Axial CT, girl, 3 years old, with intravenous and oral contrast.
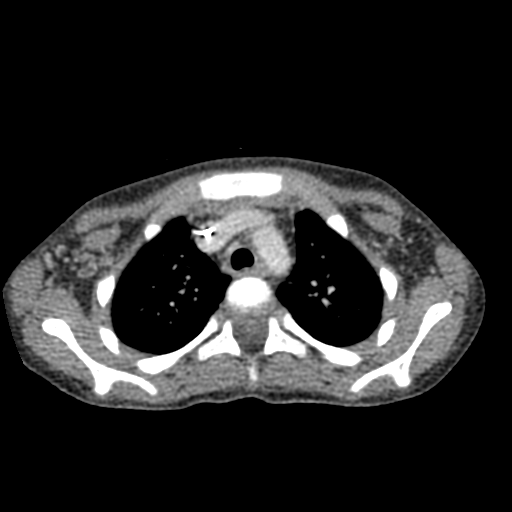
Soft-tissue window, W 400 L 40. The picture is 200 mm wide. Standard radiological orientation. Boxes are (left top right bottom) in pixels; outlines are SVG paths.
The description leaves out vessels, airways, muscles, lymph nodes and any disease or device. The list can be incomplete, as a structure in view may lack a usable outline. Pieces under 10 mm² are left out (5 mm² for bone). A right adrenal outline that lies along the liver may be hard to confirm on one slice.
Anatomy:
- Right lung: outline M177 218H182L187 225V238L229 279L223 297L201 330L180 347L155 353L129 345L119 337L112 315L114 297L130 263Z
- Spinal canal: outline M247 320L259 321L264 329L263 341L258 347L253 349L244 348L236 338L235 332L237 326Z
- Esophagus: (248 260 271 276)
- Left lung: outline M306 210L317 215L354 248L379 282V319L367 336L353 343L334 345L317 339L298 323L277 295L282 284L292 283L289 277L297 260L295 221L296 216Z with a hole M330 284L336 290L330 297L332 304L325 308L319 299Z
- Skeleton: outline M48 318L63 320L68 325L76 343L92 360L108 368L140 377L150 383L156 392L152 394L136 383L116 379L110 384L106 392L102 394L98 393L95 390V378L86 364L62 339L46 332L43 329L42 324Z; (97 276 114 305); (100 328 118 354); outline M213 318L217 324L216 329L192 348L182 354L170 366L156 373L146 372L140 368L138 363L143 359L169 354L183 348L197 337Z; (145 224 159 237); outline M227 321L230 324L232 337L235 340L239 351L237 353L223 351L217 354L210 355L204 359H201L198 356L199 349L218 336L222 332L223 325Z; outline M239 173L275 174L281 177V186L276 192L263 196L245 194L235 195L224 199L203 196L200 182L217 175Z; outline M248 277L258 278L265 283L269 290L267 298L256 305L244 306L241 304L237 305L235 303H232L228 298L229 288L234 282L242 278Z; (250 368 256 379); outline M272 318L276 320L279 328L285 334L304 346L305 352L303 355L285 350H275L269 353L265 351V343L269 335V323L270 319Z; outline M286 314H288L292 320L313 339L323 344L352 352L358 357V360L352 365L337 364L330 361L326 355L317 347L295 334L284 325L283 319Z; (328 214 347 235); outline M444 302H448L451 305V309L428 330L415 349L408 366L407 374L409 382L406 385H398L392 374L384 373L371 379L357 391L352 390L351 388L354 383L362 376L392 362L404 354L416 338L424 315L428 309L436 303Z; (378 320 394 345); (379 268 397 298)
- Outer skin contour: outline M234 156H285L366 172L396 188L453 241L475 268L485 302L479 328L471 344L438 383L413 397L369 407L246 400L142 411L85 403L61 391L28 366L1 308L5 304L1 282L16 265L92 198L161 172Z